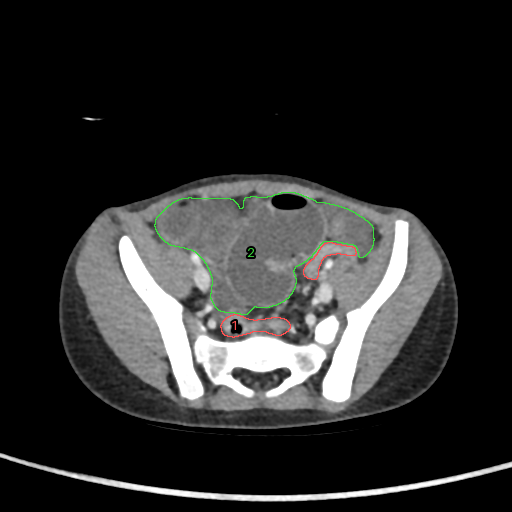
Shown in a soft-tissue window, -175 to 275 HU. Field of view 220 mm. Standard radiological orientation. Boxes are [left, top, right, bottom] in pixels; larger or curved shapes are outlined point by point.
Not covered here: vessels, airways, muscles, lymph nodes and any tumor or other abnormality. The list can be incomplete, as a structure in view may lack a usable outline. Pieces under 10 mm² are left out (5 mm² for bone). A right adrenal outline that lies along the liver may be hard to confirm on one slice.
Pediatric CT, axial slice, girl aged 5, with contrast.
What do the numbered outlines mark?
1: large bowel
2: small bowel
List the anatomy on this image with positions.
The small bowel is at outline 281,192 295,192 317,202 355,212 373,227 372,248 365,256 359,257 352,244 324,241 311,257 295,267 295,287 284,301 269,307 255,306 247,314 218,310 210,298 212,278 206,264 194,251 165,242 155,229 156,217 181,198 230,198 241,208 245,197 266,197. Large bowel: [220, 314, 290, 337]; outline 327,242 352,246 355,248 356,253 355,255 346,255 339,253 327,255 321,261 318,269 317,278 307,278 303,274 303,269 305,265 314,257 320,247. The bone is at outline 123,236 130,239 154,281 182,307 181,320 191,352 193,369 203,389 203,393 194,399 181,394 158,325 127,278 119,253 119,242; outline 200,335 219,342 240,342 254,336 263,336 294,346 315,344 323,349 325,357 318,369 300,383 269,397 266,393 278,387 291,375 289,368 277,367 266,371 255,371 240,366 232,368 228,373 253,392 248,397 227,385 214,383 204,365 197,360 194,347; [315, 316, 338, 344]; outline 397,220 408,224 407,260 404,273 397,287 377,309 365,331 349,397 339,402 329,400 322,393 322,385 332,363 334,352 348,324 346,315 364,304 383,279 390,262. Body surface (skin): outline 239,173 274,174 321,184 362,200 404,210 431,232 453,275 457,324 445,365 424,392 395,409 338,423 287,429 216,429 136,420 104,402 81,381 62,343 59,294 66,263 84,231 100,214 113,207 201,178.